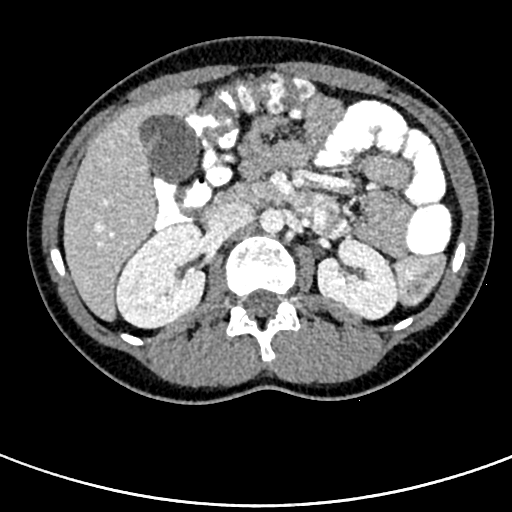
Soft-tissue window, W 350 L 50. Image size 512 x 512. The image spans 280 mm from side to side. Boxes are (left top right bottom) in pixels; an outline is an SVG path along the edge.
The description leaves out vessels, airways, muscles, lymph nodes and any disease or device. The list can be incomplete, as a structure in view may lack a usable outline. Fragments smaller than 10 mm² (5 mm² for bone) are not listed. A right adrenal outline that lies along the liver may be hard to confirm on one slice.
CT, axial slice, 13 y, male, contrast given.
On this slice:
- Liver: outline M189 88L200 91L197 102L189 111L184 114L152 111L143 115L135 125L137 150L153 184L155 220L147 236L127 257L117 274L113 290L116 316L106 321L82 299L66 258L64 218L72 184L87 149L116 117L151 98Z
- Right kidney: outline M182 223L194 224L201 231L199 265L205 276L201 299L163 326L144 328L133 325L124 319L116 304V287L122 270L153 235Z
- Gallbladder: outline M155 113H170L181 117L191 127L197 138L196 166L188 176L180 181L169 182L160 178L149 169L142 157L138 142V124L146 116Z
- Large bowel: outline M267 71L302 78L316 86L317 90L305 104L303 117L296 119L286 112H242L239 115V135L234 144L236 164L231 180L215 190L200 209L196 221L175 222L155 231L158 211L153 177L171 185L180 184L189 179L199 166V137L186 117L221 83L240 74Z; outline M442 252L447 257L446 266L441 278L431 293L414 306L407 307L402 305L399 301V286L392 264L411 254L431 256Z
- Duodenum: outline M262 180L269 182L276 189L286 194H295V204L291 207L284 204L233 200L219 205L211 212L205 222L201 221L200 217L202 211L220 190L240 181Z
- Small bowel: outline M318 92L338 98L345 106L363 99L385 102L394 107L410 126L431 138L440 157L446 183L441 203L449 207L452 215L451 237L443 250L430 254L409 252L394 259L356 237L331 239L318 235L295 215L297 193L308 188L328 194L350 222L357 220L365 187L364 178L357 173L283 168L258 178H243L238 174L237 164L241 157L236 147L250 127L251 117L264 113L285 114L301 121L308 101Z
- Vertebral canal: outline M258 289L267 290L273 293L277 298V307L269 315L255 316L246 309L245 299L247 295L252 291Z
- Left kidney: outline M345 239L359 240L369 245L385 259L391 269L398 298L393 308L383 317L373 320L361 317L318 289V263L327 257L339 258L338 244Z
- Bone: (51 249 64 275); (121 334 142 345); outline M255 236L277 241L292 259L295 278L292 285L284 293L258 287L247 294L238 295L229 287L226 265L231 252L245 239Z; outline M284 301L293 306L299 327L296 330H278L271 337L269 344L274 353V357L270 360L265 361L262 358L260 344L257 338L251 333L236 334L232 336L227 333L226 330L230 323L232 308L237 306L241 307L245 311L244 314L253 321L256 327L262 332L267 329L270 321L276 317L278 313L277 309Z; (394 318 412 329); (452 243 464 271)
- Body surface (skin): outline M230 36L305 38L347 48L388 66L420 86L449 111L471 140L483 165L493 201V243L481 286L471 306L447 338L408 373L380 389L336 401L307 399L273 390L203 405L153 399L128 389L97 369L64 336L42 300L28 257L26 222L34 186L56 143L101 94L131 72L179 48Z